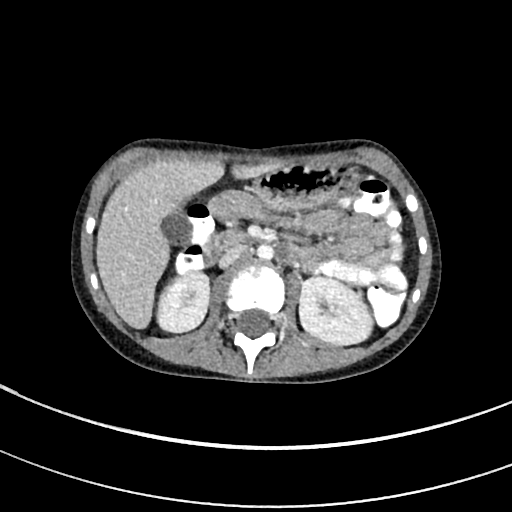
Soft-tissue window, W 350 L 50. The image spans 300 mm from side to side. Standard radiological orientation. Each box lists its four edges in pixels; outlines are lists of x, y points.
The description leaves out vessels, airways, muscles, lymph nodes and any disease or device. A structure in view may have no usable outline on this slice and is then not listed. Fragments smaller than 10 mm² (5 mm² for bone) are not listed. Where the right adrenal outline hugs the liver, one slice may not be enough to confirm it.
CT, axial slice, female aged 9, contrast given.
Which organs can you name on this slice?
Liver, right kidney, gallbladder, large intestine, duodenum, small intestine, spinal canal, stomach and left kidney.
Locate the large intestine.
Outline (197, 198) (201, 199) (207, 205) (215, 224) (215, 230) (205, 248) (207, 260) (211, 265) (204, 269) (179, 274) (176, 272) (175, 257) (179, 251) (192, 241) (194, 236) (193, 225) (185, 212) (185, 207) (190, 201); outline (362, 174) (377, 175) (391, 187) (391, 195) (399, 208) (404, 224) (405, 256) (403, 261) (397, 262) (389, 258) (391, 255) (389, 226) (384, 221) (364, 212) (340, 209) (336, 206) (336, 202) (339, 199) (351, 194) (356, 189); left=367, top=282, right=407, bottom=328.
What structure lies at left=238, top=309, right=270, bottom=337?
Spinal canal.
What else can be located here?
- Liver: outline (182, 158) (218, 159) (223, 162) (224, 171) (216, 182) (193, 193) (177, 209) (166, 211) (157, 219) (156, 226) (169, 248) (169, 256) (154, 285) (149, 321) (138, 329) (126, 323) (115, 310) (98, 272) (96, 249) (100, 223) (110, 196) (126, 175) (149, 162); left=230, top=163, right=281, bottom=178
- Right kidney: left=157, top=272, right=209, bottom=333
- Gallbladder: left=158, top=212, right=192, bottom=245
- Duodenum: outline (226, 229) (239, 230) (256, 238) (269, 239) (279, 242) (293, 242) (299, 246) (301, 250) (301, 258) (297, 265) (285, 266) (276, 260) (272, 247) (267, 243) (236, 244) (226, 249) (216, 261) (212, 262) (208, 256) (208, 248) (215, 236) (219, 232)
- Small intestine: outline (229, 188) (251, 194) (271, 212) (341, 210) (362, 213) (381, 221) (388, 229) (390, 252) (387, 259) (401, 264) (407, 289) (397, 289) (379, 280) (364, 287) (355, 287) (328, 275) (304, 274) (298, 266) (303, 259) (303, 245) (311, 244) (311, 237) (248, 219) (226, 224) (216, 220) (208, 200)
- Stomach: outline (306, 163) (353, 165) (359, 171) (355, 187) (331, 203) (315, 208) (277, 211) (260, 201) (254, 190) (254, 182) (259, 176) (283, 166)
- Left kidney: outline (313, 276) (326, 276) (338, 280) (362, 299) (373, 322) (368, 337) (356, 343) (337, 345) (318, 339) (304, 329) (299, 317) (300, 292) (302, 283)
- Bones: left=86, top=218, right=94, bottom=232; left=91, top=275, right=97, bottom=287; left=228, top=267, right=283, bottom=313; outline (238, 332) (252, 340) (268, 332) (271, 332) (274, 335) (274, 343) (272, 345) (264, 346) (257, 353) (253, 361) (253, 366) (250, 373) (248, 372) (248, 363) (244, 351) (234, 342) (235, 335); left=406, top=195, right=417, bottom=210; left=412, top=290, right=419, bottom=301; left=419, top=238, right=426, bottom=253
- Skin surface: outline (145, 138) (202, 140) (251, 148) (363, 139) (388, 149) (403, 164) (425, 196) (439, 239) (439, 290) (431, 314) (420, 332) (384, 365) (352, 377) (319, 383) (251, 383) (186, 377) (153, 371) (123, 357) (99, 334) (80, 305) (72, 283) (70, 246) (76, 209) (91, 176) (116, 150)